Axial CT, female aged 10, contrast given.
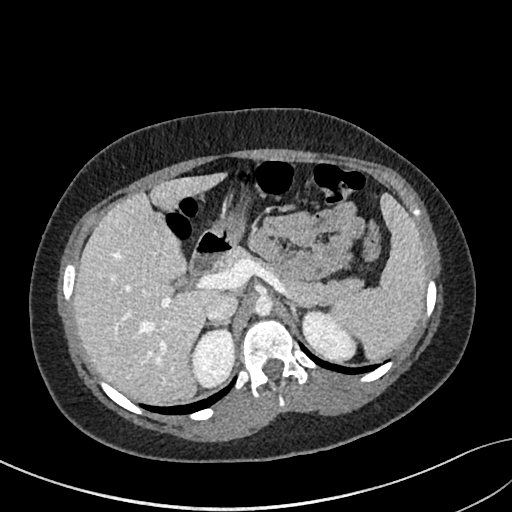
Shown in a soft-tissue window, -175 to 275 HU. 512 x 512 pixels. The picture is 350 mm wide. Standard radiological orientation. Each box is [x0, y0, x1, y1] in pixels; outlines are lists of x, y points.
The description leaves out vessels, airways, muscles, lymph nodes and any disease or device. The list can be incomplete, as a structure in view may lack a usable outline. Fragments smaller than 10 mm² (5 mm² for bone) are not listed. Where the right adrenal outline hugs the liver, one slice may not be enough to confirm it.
On this slice:
Liver: outline 214,174 224,175 212,186 181,198 164,211 151,205 162,214 163,223 179,244 185,260 185,270 170,280 171,287 179,292 218,292 206,302 205,317 189,350 195,394 176,403 142,403 120,392 101,376 80,338 73,297 82,254 98,223 122,200 142,191 149,194 154,186 170,180. Right lung at outline 223,390 226,390 226,392 216,401 202,409 198,409 190,413 162,413 153,409 155,407 169,408 171,406 185,406 187,404 193,404 201,400 206,400. The large bowel is at outline 190,196 193,196 197,199 199,203 199,210 192,221 191,235 187,239 181,240 166,223 165,214 175,207 180,201; outline 264,160 282,160 293,164 295,169 294,182 291,188 283,195 273,196 258,191 240,180 239,176 241,173; outline 322,162 334,163 345,168 361,171 366,177 365,187 343,201 334,204 326,204 312,174 314,164; outline 370,220 374,220 378,223 382,233 382,245 379,257 376,261 371,263 363,259 360,246 360,241 366,231. Duodenum at outline 206,230 218,235 231,248 221,257 214,270 200,275 194,275 190,272 188,267 190,258 198,238. Right kidney at outline 218,329 226,330 231,335 235,352 234,364 230,374 224,381 215,386 204,388 199,384 193,372 191,361 192,352 196,342 203,335 209,331. Stomach: outline 244,194 250,195 247,227 239,243 233,246 228,243 219,233 213,231 211,228 215,223 228,215 236,205 240,197. Pancreas: outline 237,247 242,248 282,275 298,282 309,284 326,283 332,278 341,280 348,276 356,275 361,277 365,284 361,289 343,295 322,306 302,303 290,298 286,286 273,273 251,257 244,256 235,261 229,268 221,269 220,263 222,260. The small bowel is at outline 348,201 356,203 358,214 365,221 364,230 351,248 349,263 324,277 305,281 290,276 266,262 248,246 250,232 266,215 322,210. Vertebral canal: outline 273,358 280,359 283,362 282,373 277,380 270,379 263,370 263,366 266,361. Left adrenal at outline 283,298 293,303 310,307 294,307 299,325 294,321 291,308 283,300. The left kidney is at outline 310,311 321,311 328,314 352,335 356,342 356,351 351,359 346,361 331,360 320,355 312,348 302,333 303,318 305,314. The left lung is at outline 315,359 344,368 367,369 361,372 344,372 328,368 317,362. Spleen at outline 385,193 408,213 419,230 425,251 426,289 421,315 407,338 388,355 369,360 362,342 330,313 330,309 338,301 381,282 392,236 380,207 380,198. Bone: outline 69,265 72,266 74,269 74,280 72,291 69,297 66,298 63,290 63,285 66,268; outline 102,383 107,384 119,392 136,406 141,412 136,413 115,402 105,392 102,387; [191, 408, 212, 420]; [236, 371, 247, 388]; outline 264,321 279,323 291,338 291,354 293,355 299,349 314,364 314,367 308,367 297,359 295,360 307,375 305,381 300,383 293,374 287,376 282,374 284,362 281,359 269,356 261,367 267,380 255,388 258,394 255,396 251,387 250,373 245,364 243,346 248,331 254,325; outline 389,362 391,363 389,369 378,378 370,381 362,381 361,379 365,375; outline 430,282 433,282 435,286 435,302 431,312 428,314 426,301 427,289. Body surface (skin): outline 248,108 301,108 345,120 400,154 433,183 459,223 473,265 475,308 465,349 449,376 411,411 373,433 326,451 269,461 206,464 160,461 114,449 90,437 66,418 52,399 38,368 30,334 28,302 40,241 72,180 90,159 114,141 141,128 175,118.